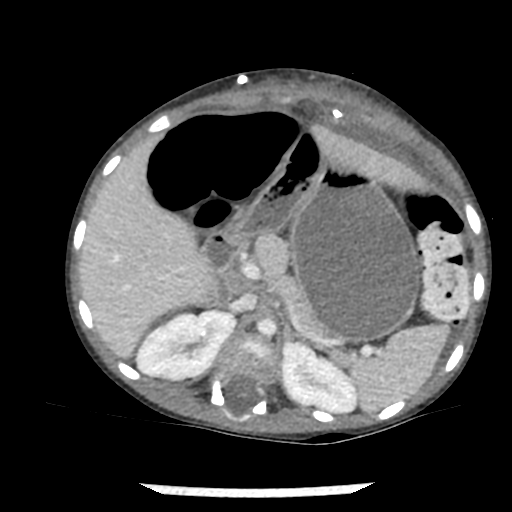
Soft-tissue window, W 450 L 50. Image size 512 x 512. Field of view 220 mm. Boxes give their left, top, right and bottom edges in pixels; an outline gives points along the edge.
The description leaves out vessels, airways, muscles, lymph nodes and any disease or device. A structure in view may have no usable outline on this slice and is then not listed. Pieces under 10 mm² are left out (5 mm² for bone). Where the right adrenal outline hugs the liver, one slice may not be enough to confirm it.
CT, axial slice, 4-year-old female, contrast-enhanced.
On this slice:
Spinal canal at left=223, top=375, right=261, bottom=411. The liver is at outline (155, 135) (158, 138) (149, 149) (143, 167) (145, 189) (158, 208) (179, 217) (192, 229) (199, 249) (211, 265) (213, 286) (205, 298) (175, 309) (153, 323) (140, 338) (132, 357) (123, 359) (110, 349) (96, 326) (82, 287) (80, 259) (88, 216) (98, 194) (119, 163); left=255, top=235, right=287, bottom=279; outline (313, 123) (351, 138) (407, 165) (425, 177) (429, 181) (429, 187) (425, 189) (405, 189) (354, 167) (332, 161) (320, 149) (311, 128); about 37.9 cm² on this slice. Spleen: outline (436, 324) (447, 324) (449, 332) (424, 383) (407, 398) (380, 411) (363, 411) (358, 404) (357, 388) (349, 373) (350, 368) (364, 358) (378, 357) (388, 339) (396, 332); about 9.6 cm² on this slice. Stomach: outline (307, 128) (326, 159) (366, 174) (380, 187) (411, 237) (419, 276) (415, 300) (404, 320) (378, 337) (347, 339) (325, 329) (314, 317) (290, 258) (289, 242) (294, 217) (274, 233) (247, 236) (237, 229) (254, 202) (275, 180); about 38.9 cm² on this slice. Pancreas at outline (285, 275) (288, 275) (295, 280) (311, 316) (319, 326) (332, 336) (317, 335) (308, 331) (299, 323) (291, 301) (285, 293) (272, 282) (279, 280); left=327, top=349, right=356, bottom=368; about 2.6 cm² on this slice. Duodenum at outline (223, 229) (234, 229) (246, 239) (236, 258) (227, 270) (226, 275) (230, 284) (231, 299) (224, 309) (217, 307) (198, 307) (198, 303) (207, 299) (214, 292) (215, 286) (212, 262) (201, 246) (211, 234); about 3.7 cm² on this slice. The small intestine is at left=188, top=197, right=234, bottom=237; about 2.2 cm² on this slice. Large intestine: outline (263, 107) (291, 111) (301, 118) (305, 126) (275, 177) (260, 193) (242, 203) (212, 196) (182, 214) (169, 213) (152, 200) (144, 180) (146, 163) (153, 146) (173, 124) (195, 112); outline (428, 189) (450, 197) (465, 220) (473, 270) (473, 294) (467, 318) (459, 328) (446, 321) (428, 319) (418, 310) (420, 265) (402, 195) (405, 191); about 35.4 cm² on this slice. Left adrenal gland at left=282, top=324, right=294, bottom=340. The right kidney is at outline (211, 309) (233, 314) (237, 323) (205, 371) (179, 381) (140, 372) (136, 365) (138, 349) (154, 329) (179, 314) (189, 312) (198, 315); about 9.2 cm² on this slice. Left kidney: outline (291, 340) (307, 344) (347, 375) (354, 385) (356, 394) (356, 405) (351, 411) (333, 413) (316, 409) (310, 405) (301, 405) (288, 395) (282, 381) (282, 347) (285, 342); about 7.0 cm² on this slice. Skeleton: left=74, top=221, right=85, bottom=248; left=79, top=300, right=92, bottom=327; left=103, top=156, right=120, bottom=175; left=118, top=363, right=139, bottom=379; left=149, top=116, right=169, bottom=131; left=211, top=380, right=223, bottom=405; left=244, top=342, right=264, bottom=356; left=252, top=401, right=265, bottom=414; left=313, top=410, right=332, bottom=422; left=378, top=400, right=404, bottom=419; left=445, top=345, right=463, bottom=371; left=466, top=205, right=480, bottom=233; left=474, top=273, right=484, bottom=299. Outer skin contour: outline (274, 68) (335, 74) (360, 82) (393, 101) (453, 155) (471, 186) (487, 227) (491, 250) (489, 298) (479, 334) (465, 365) (450, 386) (424, 410) (401, 424) (376, 433) (277, 442) (181, 423) (144, 405) (114, 382) (84, 347) (70, 315) (65, 287) (68, 235) (84, 186) (106, 151) (142, 118) (198, 86) (233, 74).